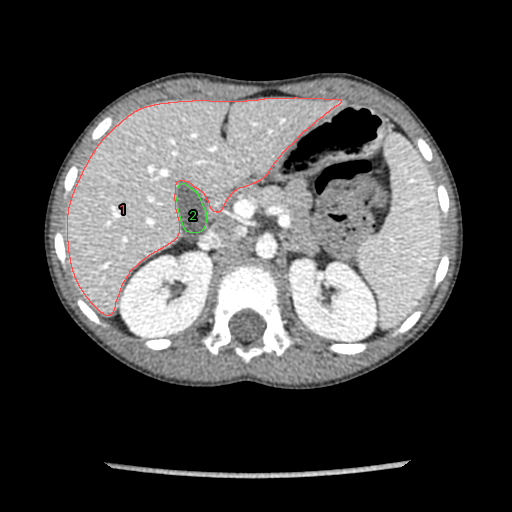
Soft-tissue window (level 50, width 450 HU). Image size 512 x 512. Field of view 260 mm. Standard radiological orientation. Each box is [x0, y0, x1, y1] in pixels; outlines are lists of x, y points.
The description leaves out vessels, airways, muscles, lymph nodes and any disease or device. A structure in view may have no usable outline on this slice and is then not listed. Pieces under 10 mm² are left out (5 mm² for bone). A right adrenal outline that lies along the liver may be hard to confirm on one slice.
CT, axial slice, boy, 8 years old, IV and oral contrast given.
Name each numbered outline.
1: liver
2: gallbladder
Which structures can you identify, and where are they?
[{"structure": "spinal canal", "location": ["[232, 309, 263, 339]"]},
{"structure": "liver", "location": ["outline 294,97 340,99 341,102 305,130 263,178 235,190 218,212 210,208 200,190 187,181 178,181 174,195 179,220 177,237 129,272 110,315 100,312 74,277 68,252 67,214 80,175 101,140 128,115 154,104"]},
{"structure": "gallbladder", "location": ["[176, 183, 207, 232]"]},
{"structure": "spleen", "location": ["outline 392,132 402,135 412,144 431,175 439,214 439,239 435,266 425,295 397,325 384,329 380,321 378,296 356,262 356,254 366,240 382,230 388,217 393,189 384,143"]},
{"structure": "stomach", "location": ["outline 343,103 368,107 389,119 389,127 377,152 373,155 343,158 300,177 285,180 273,178 272,170 292,146"]},
{"structure": "pancreas", "location": ["[258, 187, 278, 203]"]},
{"structure": "small intestine", "location": ["outline 299,179 302,179 305,182 308,189 309,230 318,248 315,256 302,255 291,248 289,235 292,219 288,210 279,201 280,195 289,184"]},
{"structure": "large intestine", "location": ["outline 357,159 371,161 373,171 383,187 385,199 370,217 376,232 361,242 349,258 339,260 326,253 316,238 312,179 326,167"]},
{"structure": "right kidney", "location": ["outline 196,251 208,254 211,259 205,301 197,317 185,327 167,335 141,337 133,333 119,308 130,281 159,257 182,257"]},
{"structure": "left kidney", "location": ["outline 299,259 320,263 342,262 357,275 375,303 375,325 369,334 356,340 335,339 314,331 301,319 289,280 291,266"]},
{"structure": "bones", "location": ["[54, 233, 65, 262]", "[64, 167, 77, 190]", "[78, 299, 99, 323]", "[92, 118, 111, 139]", "[146, 338, 170, 350]", "outline 252,266 270,274 276,288 275,305 283,322 283,330 292,339 280,355 277,355 274,350 265,351 263,336 267,322 257,311 250,307 243,307 228,320 229,342 220,346 214,354 204,340 214,328 216,315 214,310 218,305 220,284 229,270 235,271 242,267 248,269", "[236, 348, 261, 361]", "[331, 343, 365, 354]", "[398, 311, 420, 332]", "[417, 139, 432, 160]", "[435, 256, 448, 284]", "[437, 186, 449, 212]"]},
{"structure": "skin surface", "location": ["outline 186,72 246,80 273,80 331,72 351,74 385,88 416,114 435,140 453,176 461,210 462,245 457,277 445,305 429,328 409,347 371,371 323,387 289,389 251,382 188,386 161,381 129,367 100,347 73,320 52,282 44,241 46,209 60,166 85,127 112,101 151,80"]}]